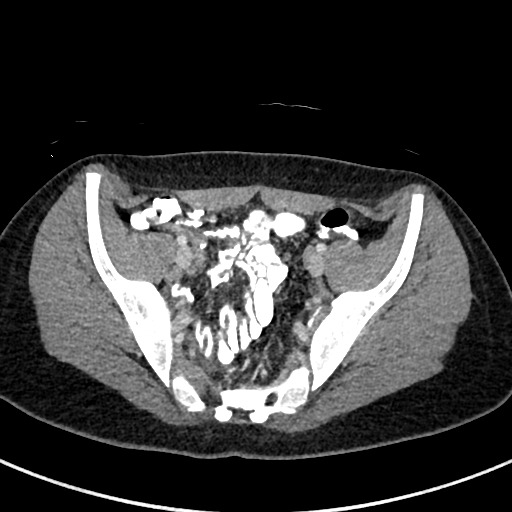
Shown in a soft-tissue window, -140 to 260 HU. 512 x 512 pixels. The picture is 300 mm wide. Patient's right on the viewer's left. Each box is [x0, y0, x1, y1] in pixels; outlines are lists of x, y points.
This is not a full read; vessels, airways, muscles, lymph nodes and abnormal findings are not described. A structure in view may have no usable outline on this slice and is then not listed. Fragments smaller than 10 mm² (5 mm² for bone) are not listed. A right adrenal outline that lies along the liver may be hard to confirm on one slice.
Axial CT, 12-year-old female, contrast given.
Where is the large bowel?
At [129, 203, 158, 230]; [315, 205, 359, 240]; area 6.3 cm².
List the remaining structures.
- Small bowel: outline 164,195 177,197 189,209 213,213 219,224 237,223 258,208 271,216 277,212 293,212 306,222 302,231 284,238 269,230 269,240 289,271 273,292 273,318 260,336 229,363 211,364 202,357 194,341 194,323 198,317 213,322 220,307 227,302 239,310 244,290 250,284 248,277 236,268 227,283 212,290 206,269 221,243 211,239 206,247 198,249 183,235 157,229 159,214 152,200; [170, 283, 196, 304]; area 39.0 cm²
- Bone: outline 89,172 100,175 98,216 102,240 112,265 126,279 151,283 169,312 172,344 169,385 164,383 147,360 124,313 96,269 87,231 85,190 86,174; outline 178,376 182,376 193,388 199,399 203,403 204,407 201,410 190,411 188,409 189,407 183,404 178,399 172,384 172,381; outline 302,367 305,367 309,372 307,376 308,389 304,402 296,406 294,412 275,411 270,413 264,421 254,422 250,418 250,414 254,411 253,409 227,406 226,408 231,412 229,419 220,421 215,417 215,409 223,403 221,392 242,388 265,389 278,386 294,370 with a hole 272,391 277,393 278,399 272,406 265,406 263,404 265,398; outline 418,193 423,196 422,217 405,279 366,322 334,370 313,390 310,348 314,332 331,311 332,302 342,293 371,289 389,273 404,240 412,196
- Body surface (skin): outline 209,150 321,156 412,171 439,185 478,229 510,280 510,400 482,417 428,437 345,455 292,461 199,460 124,449 52,427 2,402 1,228 48,180 87,156